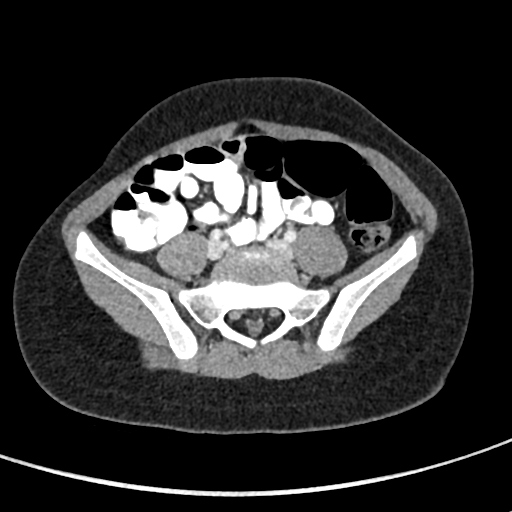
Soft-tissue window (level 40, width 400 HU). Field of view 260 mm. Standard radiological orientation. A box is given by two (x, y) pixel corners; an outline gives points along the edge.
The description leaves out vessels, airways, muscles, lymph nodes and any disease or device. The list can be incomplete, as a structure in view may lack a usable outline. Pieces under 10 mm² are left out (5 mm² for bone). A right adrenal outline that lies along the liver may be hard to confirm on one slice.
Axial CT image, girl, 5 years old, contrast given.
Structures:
Large intestine at outline (125, 190) (128, 191) (143, 208) (160, 218) (156, 242) (146, 251) (136, 252) (125, 249) (114, 238) (111, 226) (111, 208) (116, 197); (187, 224)-(205, 232); outline (295, 138) (348, 143) (385, 180) (394, 195) (394, 211) (389, 223) (391, 231) (385, 244) (373, 251) (356, 247) (347, 235) (350, 226) (344, 213) (343, 196) (334, 199) (314, 196) (288, 176) (283, 166) (283, 149) (286, 142); 24.5 cm². Small intestine at outline (250, 133) (266, 134) (281, 140) (280, 165) (283, 173) (306, 195) (330, 202) (335, 210) (335, 221) (329, 225) (304, 225) (288, 220) (265, 240) (244, 246) (233, 245) (228, 232) (222, 227) (189, 221) (179, 233) (158, 245) (163, 219) (141, 203) (130, 189) (129, 181) (135, 171) (163, 153); 37.0 cm². Bones: outline (82, 233) (117, 269) (139, 282) (166, 293) (178, 316) (195, 339) (196, 349) (190, 357) (183, 359) (174, 352) (158, 320) (132, 291) (77, 257) (76, 243) (78, 236); outline (223, 281) (252, 286) (287, 282) (304, 290) (323, 290) (328, 298) (311, 318) (272, 340) (266, 338) (285, 318) (281, 309) (245, 307) (229, 310) (223, 316) (224, 322) (235, 332) (251, 339) (253, 344) (248, 346) (225, 336) (215, 327) (207, 327) (197, 322) (180, 300) (180, 294) (185, 290) (195, 290); outline (410, 238) (415, 242) (414, 256) (380, 282) (366, 296) (353, 314) (338, 344) (331, 349) (322, 348) (318, 342) (320, 334) (342, 290) (386, 262). Skin surface at outline (255, 76) (308, 78) (338, 88) (430, 159) (455, 188) (471, 234) (474, 293) (465, 340) (449, 377) (435, 395) (408, 411) (365, 425) (331, 431) (255, 435) (183, 433) (105, 421) (67, 408) (37, 383) (24, 361) (16, 337) (13, 288) (26, 246) (54, 207) (151, 107) (196, 84).